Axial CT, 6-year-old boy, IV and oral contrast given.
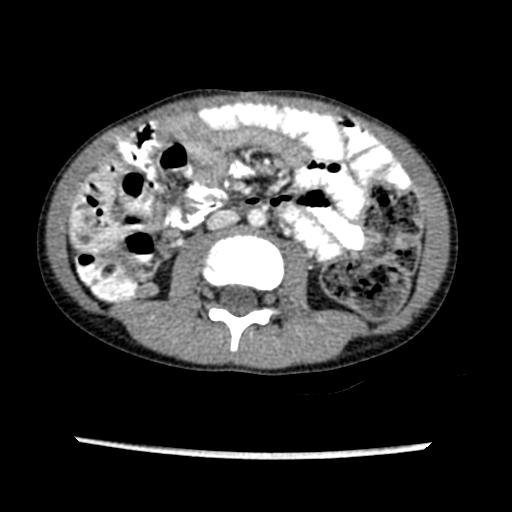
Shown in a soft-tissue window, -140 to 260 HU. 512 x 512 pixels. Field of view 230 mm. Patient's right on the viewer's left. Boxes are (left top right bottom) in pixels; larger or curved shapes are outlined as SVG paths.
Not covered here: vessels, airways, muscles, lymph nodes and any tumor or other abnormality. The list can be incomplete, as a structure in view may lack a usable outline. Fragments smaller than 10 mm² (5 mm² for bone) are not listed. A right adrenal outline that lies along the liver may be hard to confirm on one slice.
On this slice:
Large intestine at outline M108 152L125 156L143 175L145 201L155 222L159 244V253L152 268L153 292L120 302L103 301L88 290L78 275L67 234L68 214L74 198L87 174Z; outline M380 183L399 188L411 187L419 194L423 206V231L421 254L407 300L393 317L376 323L331 298L322 286L321 273L329 263L351 256L365 247L362 215L369 193Z. Small intestine: outline M237 101L274 104L349 118L381 142L398 160L409 180L405 185L378 181L370 187L360 210L365 240L357 249L319 262L266 207L244 203L247 194L274 195L294 180L290 168L283 161L260 150L241 152L242 160L257 173L237 179L228 188L223 206L181 233L166 234L159 229L147 202L144 173L128 154L118 148V144L137 127L155 118Z. The skeleton is at outline M236 235H250L265 240L276 248L283 263V275L275 287L258 289L238 283L216 285L206 279L203 271L212 247L218 241Z; outline M211 308L224 309L236 317H242L255 310L263 309L271 310L272 313L265 324L254 322L248 325L242 331L239 337L237 348L234 351H232L230 349V329L223 321H215L210 318L209 311Z. The outer skin contour is at outline M197 89L299 90L324 95L389 124L422 150L447 189L458 234L457 260L449 289L422 330L386 353L346 367L291 375H258L198 371L156 363L97 339L60 310L45 286L37 256L40 211L56 175L84 142L109 124L168 96Z.